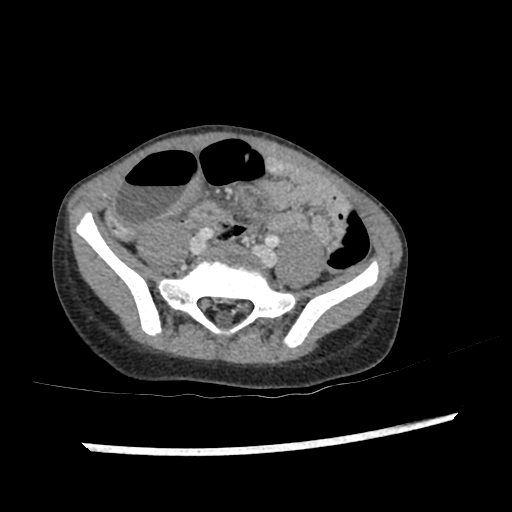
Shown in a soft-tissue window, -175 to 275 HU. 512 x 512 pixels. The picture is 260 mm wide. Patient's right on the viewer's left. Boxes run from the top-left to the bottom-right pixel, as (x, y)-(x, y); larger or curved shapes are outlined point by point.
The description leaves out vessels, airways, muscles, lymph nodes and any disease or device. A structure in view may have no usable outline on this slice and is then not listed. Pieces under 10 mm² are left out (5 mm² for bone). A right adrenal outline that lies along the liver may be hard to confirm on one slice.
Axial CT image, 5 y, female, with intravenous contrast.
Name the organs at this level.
Small intestine and large intestine.
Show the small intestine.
Outline (225, 137) (243, 138) (267, 152) (318, 172) (348, 196) (353, 205) (347, 209) (341, 235) (328, 252) (315, 235) (306, 231) (258, 236) (255, 233) (257, 225) (240, 210) (231, 186) (209, 187) (207, 191) (232, 217) (196, 231) (190, 231) (174, 215) (136, 228) (116, 214) (111, 203) (114, 192) (127, 169) (141, 157) (162, 148) (196, 151).
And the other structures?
- Large intestine: outline (109, 206) (114, 214) (123, 223) (133, 228) (137, 232) (137, 235) (133, 241) (123, 241) (110, 233) (105, 220) (105, 212); (213, 220)-(255, 243); outline (351, 208) (354, 208) (359, 212) (369, 232) (372, 246) (371, 252) (368, 257) (358, 265) (340, 273) (332, 273) (326, 268) (326, 260) (344, 232) (346, 217)
- Bones: outline (88, 212) (91, 214) (97, 230) (106, 245) (146, 283) (157, 311) (161, 329) (154, 335) (142, 329) (137, 306) (127, 284) (76, 231) (80, 221); outline (203, 262) (210, 265) (218, 262) (229, 268) (256, 272) (271, 290) (292, 295) (294, 303) (290, 309) (277, 316) (259, 316) (232, 332) (230, 330) (253, 311) (253, 302) (246, 298) (209, 295) (199, 297) (195, 303) (203, 315) (220, 331) (216, 333) (188, 312) (172, 307) (159, 287) (162, 280) (182, 279); outline (374, 261) (377, 264) (378, 272) (377, 278) (373, 284) (329, 307) (314, 322) (302, 342) (298, 345) (290, 347) (285, 342) (284, 340) (286, 336) (312, 299) (351, 281)
- Skin surface: outline (198, 126) (258, 131) (288, 140) (360, 186) (394, 217) (403, 233) (407, 250) (405, 287) (395, 338) (386, 355) (375, 366) (357, 375) (296, 389) (256, 390) (198, 382) (150, 382) (128, 377) (113, 368) (74, 331) (60, 304) (52, 268) (55, 225) (64, 198) (85, 177) (156, 138)